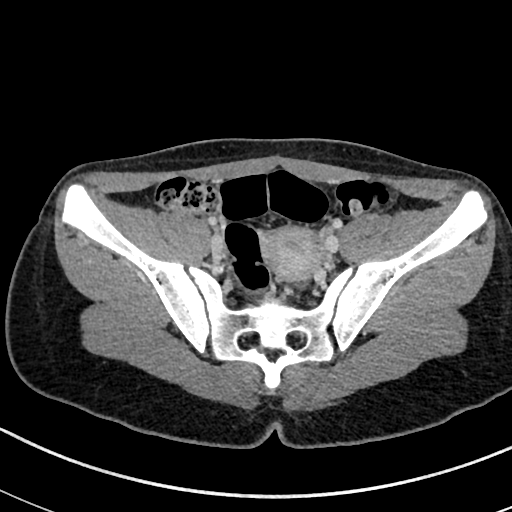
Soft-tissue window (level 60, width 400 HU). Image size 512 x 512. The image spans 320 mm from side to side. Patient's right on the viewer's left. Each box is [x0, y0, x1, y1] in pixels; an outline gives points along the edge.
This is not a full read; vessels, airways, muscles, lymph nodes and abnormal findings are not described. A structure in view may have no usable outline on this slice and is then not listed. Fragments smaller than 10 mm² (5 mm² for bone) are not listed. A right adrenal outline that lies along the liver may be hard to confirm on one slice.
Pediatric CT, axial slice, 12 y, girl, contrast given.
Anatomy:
[{"structure": "large intestine", "location": ["outline 277,168 319,186 329,198 329,209 323,218 310,223 292,221 272,212 268,214 256,232 270,271 271,284 264,295 247,298 230,274 220,231 219,210 209,215 167,211 155,204 153,192 157,183 175,175 204,180 217,188 226,180", "outline 356,179 370,179 383,182 388,187 391,195 388,203 383,207 358,215 349,217 344,216 340,209 339,200 335,194 335,187 337,184 342,182"]},
{"structure": "uterus and cervix", "location": ["outline 285,224 299,225 310,230 316,236 321,248 322,261 320,266 310,277 302,281 294,282 279,278 273,272 264,253 263,244 266,235 274,228"]},
{"structure": "bones", "location": ["outline 73,185 83,187 103,216 138,249 154,259 183,266 203,301 207,319 209,331 202,352 177,326 153,284 137,265 63,221 66,193", "outline 470,191 479,194 486,213 485,220 451,249 402,274 345,349 340,349 334,332 337,298 331,319 324,329 332,348 331,357 319,361 305,359 284,366 275,387 266,385 265,373 258,364 216,356 206,300 189,271 191,266 217,282 222,303 228,310 259,307 266,302 296,310 312,310 321,304 327,289 342,272 349,268 352,270 342,291 363,263 396,258 423,241 449,217 with a hole 252,329 260,334 263,345 281,347 287,353 271,363 254,349 240,350 235,342 237,336 with a hole 291,330 307,334 308,342 304,348 294,351 285,344 284,337"]},
{"structure": "skin surface", "location": ["outline 217,138 344,140 426,164 459,170 480,180 496,197 511,223 510,393 438,427 400,439 322,449 294,449 276,439 269,439 250,449 231,451 196,447 139,433 49,399 29,387 10,361 1,323 16,260 56,184 81,164"]}]